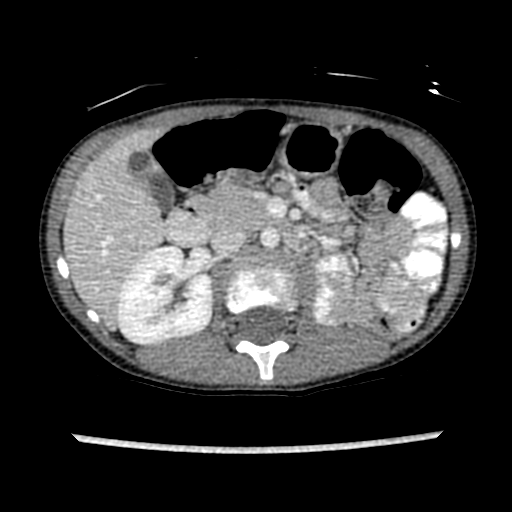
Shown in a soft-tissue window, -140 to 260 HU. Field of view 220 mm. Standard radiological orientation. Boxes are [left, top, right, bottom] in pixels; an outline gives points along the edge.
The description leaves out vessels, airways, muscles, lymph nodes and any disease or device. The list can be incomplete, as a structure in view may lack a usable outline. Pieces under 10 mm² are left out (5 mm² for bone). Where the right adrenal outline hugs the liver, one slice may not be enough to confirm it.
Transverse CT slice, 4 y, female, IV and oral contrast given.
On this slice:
Spinal canal at outline 259,307 266,307 275,310 280,314 284,323 279,337 274,342 266,346 259,346 249,341 242,327 244,316 250,310. Liver: outline 164,125 169,127 150,146 134,149 127,158 127,168 147,188 161,219 162,240 138,255 126,270 117,301 116,328 112,330 86,305 72,280 62,237 68,198 83,169 109,144 132,130; about 22.0 cm² on this slice. Gallbladder: outline 137,150 143,150 147,152 166,174 174,195 173,202 169,207 165,209 160,207 144,178 129,169 128,162 130,156 134,151; about 2.5 cm² on this slice. Stomach at outline 302,121 322,122 334,127 339,133 339,148 333,167 325,173 311,176 296,175 291,173 282,163 281,153 286,137 290,129; about 5.0 cm² on this slice. Duodenum at outline 215,191 238,192 253,198 276,218 289,221 309,232 319,244 321,253 310,260 297,258 288,250 277,228 271,224 253,230 218,231 210,235 205,243 194,247 173,244 164,231 164,219 168,211 182,202; about 9.7 cm² on this slice. Small intestine at [202, 186, 214, 194]; outline 324,176 333,176 346,204 371,222 394,222 406,201 418,191 427,192 443,202 448,218 447,255 441,279 429,299 422,322 411,307 403,304 352,327 324,327 311,318 308,310 310,278 322,256 323,246 298,217 292,204 291,189 297,180; about 29.7 cm² on this slice. Large intestine: outline 256,107 281,110 291,116 277,154 261,171 183,190 176,186 151,151 163,134 186,123; outline 360,125 386,130 406,144 426,166 435,188 424,187 414,191 392,220 374,220 355,210 338,180 342,144 349,131; outline 399,308 406,308 413,313 417,320 417,328 411,336 396,342 391,342 387,340 380,331 378,327 378,322 383,313; about 28.0 cm² on this slice. Right kidney at outline 161,244 179,246 191,264 209,275 211,318 204,328 190,335 158,345 141,345 122,333 119,324 120,296 131,265 145,251; about 13.7 cm² on this slice. The skeleton is at [57, 258, 68, 277]; [87, 310, 97, 322]; outline 241,271 255,274 253,278 260,282 268,274 270,275 277,271 285,274 289,283 284,291 277,294 279,298 278,301 272,304 263,303 253,305 236,313 227,305 229,300 228,295 230,293 229,288 238,278; outline 243,340 248,341 257,346 266,346 279,340 285,342 288,345 288,348 285,351 280,352 276,356 272,366 272,377 270,379 263,379 260,376 260,370 257,363 247,352 239,352 236,349 236,346; [451, 235, 459, 246]. Outer skin contour at outline 210,99 234,99 255,104 306,100 358,106 412,122 447,150 465,180 473,203 476,253 471,280 459,307 432,340 395,365 330,385 289,392 224,392 173,387 136,377 107,362 81,338 54,304 40,264 40,216 56,169 79,140 107,122 156,106.